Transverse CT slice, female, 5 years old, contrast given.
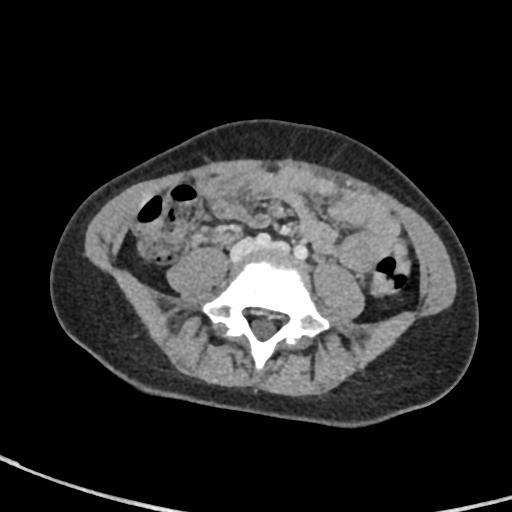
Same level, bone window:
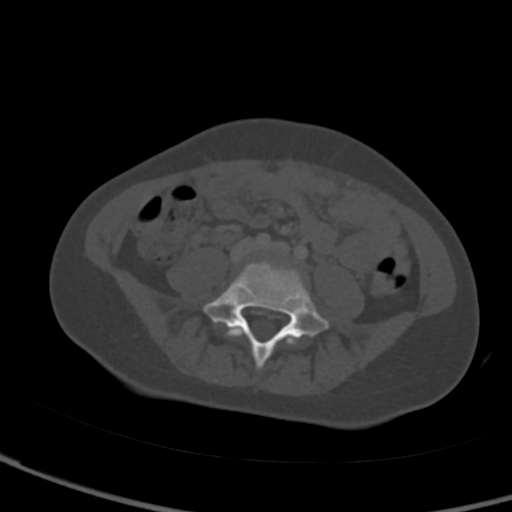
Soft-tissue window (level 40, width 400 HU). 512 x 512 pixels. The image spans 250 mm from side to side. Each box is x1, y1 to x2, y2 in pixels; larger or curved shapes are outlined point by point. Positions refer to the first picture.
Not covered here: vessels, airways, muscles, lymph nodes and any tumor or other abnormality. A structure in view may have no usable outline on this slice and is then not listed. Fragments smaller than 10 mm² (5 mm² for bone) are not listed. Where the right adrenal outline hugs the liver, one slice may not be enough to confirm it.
Structures:
| Label | Position |
|---|---|
| Small intestine | outline [284, 166, 305, 168, 342, 188, 367, 192, 383, 201, 400, 224, 399, 236, 409, 254, 409, 271, 401, 271, 398, 259, 391, 253, 380, 256, 363, 273, 342, 264, 333, 254, 316, 251, 301, 235, 300, 221, 294, 208, 278, 197, 237, 199, 248, 212, 270, 217, 264, 227, 252, 227, 239, 219, 218, 218, 196, 185, 197, 180, 206, 176, 235, 175, 258, 169, 273, 171] |
| Large intestine | outline [177, 182, 191, 184, 198, 190, 203, 202, 203, 216, 200, 223, 188, 234, 187, 251, 179, 259, 166, 264, 154, 263, 138, 251, 131, 229, 132, 219, 150, 196, 164, 194]; x1=370 y1=255 x2=408 y2=297 |
| Bones | outline [261, 262, 295, 271, 327, 326, 313, 335, 304, 334, 291, 343, 281, 339, 259, 367, 249, 339, 244, 334, 229, 334, 228, 327, 223, 322, 214, 321, 204, 308, 219, 297, 249, 264] with a hole [252, 305, 281, 311, 288, 315, 289, 321, 271, 338, 261, 342, 254, 337, 242, 315, 242, 310] |
| Skin surface | outline [259, 118, 328, 128, 370, 147, 403, 172, 452, 227, 473, 275, 478, 331, 475, 349, 464, 374, 433, 403, 375, 425, 336, 428, 156, 397, 118, 380, 61, 326, 50, 295, 50, 270, 62, 232, 84, 200, 114, 177, 200, 132, 233, 121] |